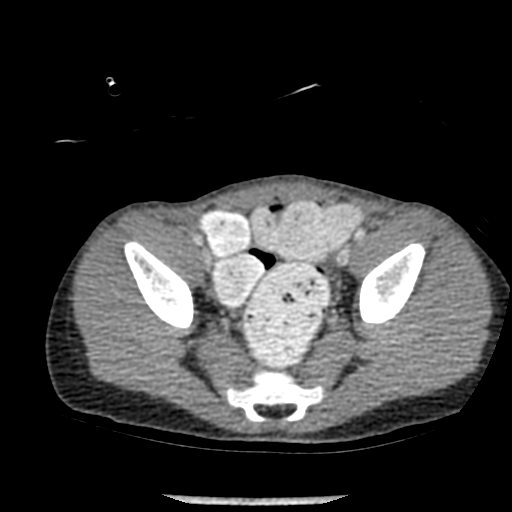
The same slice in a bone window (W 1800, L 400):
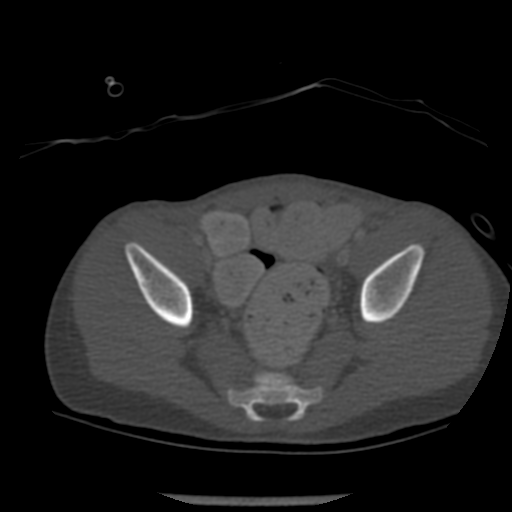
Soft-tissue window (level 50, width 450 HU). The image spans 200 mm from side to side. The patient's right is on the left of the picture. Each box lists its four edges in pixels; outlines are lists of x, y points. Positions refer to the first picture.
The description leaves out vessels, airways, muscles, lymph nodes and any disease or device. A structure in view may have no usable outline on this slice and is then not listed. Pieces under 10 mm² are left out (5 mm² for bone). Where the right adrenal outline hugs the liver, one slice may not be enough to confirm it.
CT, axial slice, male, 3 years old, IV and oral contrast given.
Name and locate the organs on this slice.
The large intestine is at outline (284, 199) (313, 199) (328, 204) (348, 200) (360, 206) (366, 217) (345, 244) (327, 260) (332, 283) (331, 304) (308, 354) (290, 369) (274, 370) (257, 363) (246, 347) (241, 330) (244, 307) (225, 307) (217, 300) (212, 284) (212, 254) (198, 222) (200, 216) (212, 208) (234, 210) (245, 215) (257, 206); about 27.7 cm² on this slice. The skeleton is at outline (129, 242) (141, 245) (186, 283) (193, 306) (192, 320) (186, 328) (176, 327) (164, 321) (146, 303) (125, 254) (125, 245); outline (262, 372) (282, 373) (291, 378) (295, 385) (303, 389) (310, 390) (319, 386) (322, 389) (322, 397) (319, 401) (308, 405) (301, 418) (290, 421) (287, 418) (296, 411) (297, 405) (295, 403) (255, 403) (252, 406) (253, 410) (263, 420) (253, 421) (247, 417) (242, 407) (234, 406) (229, 402) (227, 391) (231, 388) (237, 392) (242, 392) (254, 387) (256, 385) (255, 376); outline (412, 243) (420, 244) (424, 254) (421, 267) (406, 301) (393, 317) (381, 323) (367, 323) (361, 316) (359, 306) (360, 290) (365, 277) (384, 260). The outer skin contour is at outline (285, 174) (340, 182) (436, 208) (460, 224) (510, 280) (506, 301) (510, 301) (510, 305) (489, 359) (465, 401) (449, 415) (422, 425) (368, 439) (314, 446) (204, 440) (113, 422) (67, 405) (56, 392) (48, 371) (46, 328) (58, 285) (71, 260) (96, 226) (116, 210) (131, 204) (184, 200) (235, 182).